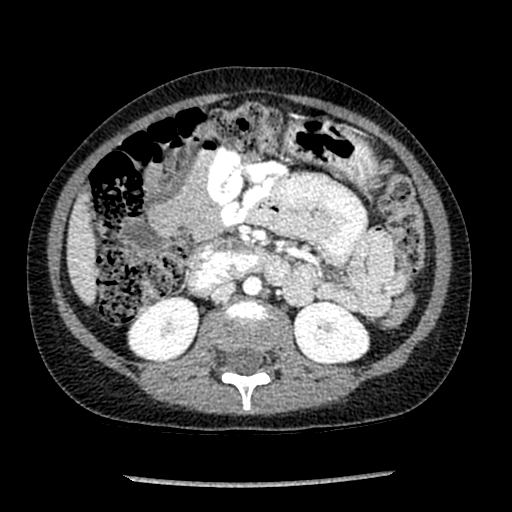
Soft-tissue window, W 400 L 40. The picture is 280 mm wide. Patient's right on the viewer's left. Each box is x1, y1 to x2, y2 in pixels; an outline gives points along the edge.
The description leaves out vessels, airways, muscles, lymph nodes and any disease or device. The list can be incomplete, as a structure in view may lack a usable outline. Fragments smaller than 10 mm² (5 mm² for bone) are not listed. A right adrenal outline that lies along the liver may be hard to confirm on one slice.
Pediatric CT, axial slice, 5-year-old boy, IV and oral contrast given.
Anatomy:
| Structure | Location |
|---|---|
| Liver | outline [82, 189, 86, 191, 88, 214, 95, 244, 95, 297, 89, 305, 81, 299, 75, 290, 67, 263, 69, 225, 76, 200] |
| Large bowel | outline [114, 148, 123, 150, 131, 158, 144, 185, 144, 212, 123, 222, 122, 236, 129, 253, 138, 259, 149, 258, 176, 241, 184, 242, 189, 250, 189, 264, 181, 291, 150, 303, 120, 325, 103, 322, 97, 313, 97, 237, 87, 183, 88, 173, 94, 164]; outline [253, 101, 277, 106, 281, 110, 283, 118, 282, 129, 277, 138, 281, 153, 258, 161, 249, 161, 241, 157, 211, 133, 206, 126, 206, 115, 210, 109, 234, 109]; outline [387, 158, 393, 161, 396, 173, 410, 179, 415, 200, 421, 211, 424, 230, 423, 263, 414, 281, 415, 298, 405, 319, 393, 329, 384, 329, 381, 324, 405, 286, 409, 272, 397, 264, 394, 238, 385, 224, 386, 217, 380, 199, 386, 189, 375, 185, 381, 175, 383, 161] |
| Small bowel | outline [195, 106, 202, 106, 205, 111, 204, 130, 243, 161, 250, 164, 276, 161, 289, 169, 320, 172, 358, 198, 367, 213, 366, 228, 380, 226, 390, 235, 395, 267, 406, 275, 405, 283, 381, 316, 367, 317, 326, 298, 317, 298, 298, 307, 289, 303, 282, 290, 296, 264, 316, 265, 325, 278, 340, 268, 328, 261, 314, 244, 258, 225, 233, 225, 198, 243, 174, 238, 145, 257, 131, 251, 125, 234, 126, 224, 146, 214, 148, 194, 139, 165, 121, 142, 160, 118] |
| Right kidney | outline [171, 297, 186, 298, 197, 308, 198, 324, 190, 344, 178, 357, 168, 361, 153, 361, 140, 357, 132, 351, 128, 342, 131, 326, 149, 308] |
| Duodenum | outline [227, 250, 253, 250, 278, 256, 290, 265, 289, 275, 282, 284, 272, 285, 258, 272, 245, 273, 221, 284, 206, 297, 191, 295, 186, 289, 186, 282, 193, 269, 211, 254] |
| Stomach | outline [306, 118, 341, 126, 368, 144, 377, 158, 379, 168, 375, 181, 370, 187, 328, 168, 299, 159, 285, 149, 283, 135, 286, 128, 291, 123] |
| Left kidney | outline [315, 302, 334, 303, 361, 322, 368, 334, 369, 344, 360, 357, 344, 363, 321, 363, 304, 355, 296, 342, 294, 321, 302, 308] |
| Bone | outline [226, 372, 235, 373, 240, 376, 252, 376, 254, 374, 263, 372, 269, 377, 270, 380, 265, 384, 257, 384, 252, 389, 249, 397, 249, 409, 244, 409, 243, 399, 239, 389, 233, 383, 226, 383, 222, 380, 222, 375]; outline [251, 301, 265, 309, 262, 311, 262, 317, 240, 317, 237, 315, 231, 318, 226, 312, 228, 308, 234, 304] |
| Body surface (skin) | outline [227, 66, 301, 68, 324, 74, 359, 90, 387, 109, 415, 136, 453, 192, 467, 230, 471, 258, 467, 325, 449, 373, 438, 388, 411, 411, 388, 421, 359, 427, 280, 434, 242, 430, 206, 432, 142, 425, 102, 417, 83, 408, 58, 385, 44, 364, 30, 321, 26, 258, 32, 220, 46, 188, 77, 147, 121, 107, 175, 78] |